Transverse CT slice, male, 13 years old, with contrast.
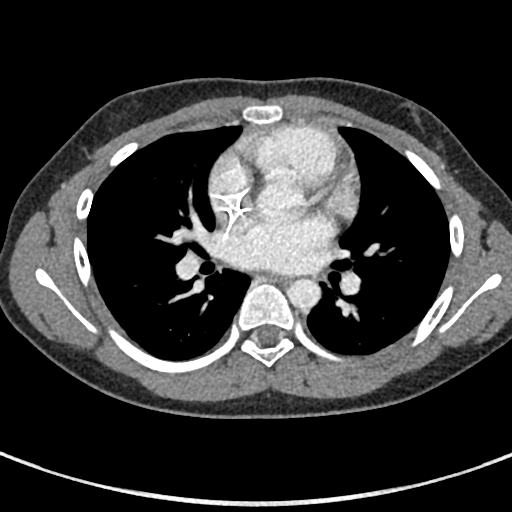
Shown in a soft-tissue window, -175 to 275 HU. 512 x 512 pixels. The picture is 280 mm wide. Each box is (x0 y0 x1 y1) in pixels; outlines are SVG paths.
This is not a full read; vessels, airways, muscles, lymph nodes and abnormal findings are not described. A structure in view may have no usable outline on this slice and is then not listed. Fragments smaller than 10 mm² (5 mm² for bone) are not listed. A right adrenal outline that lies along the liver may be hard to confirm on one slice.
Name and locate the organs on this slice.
Right lung at outline M231 126L238 127L237 136L209 164L205 179V195L213 215V227L209 229L202 222L194 206V172L187 186L186 212L181 207L177 209L178 216L186 218L190 225L181 223L168 235L158 231L151 239L185 247L173 265V278L177 282H190V287L187 291L175 293L164 304L166 306L205 292L207 278L225 270L246 276L249 284L231 321L208 349L184 359L159 357L128 334L100 292L88 254L90 209L106 179L135 152L165 136Z with a hole M208 291L214 295V298L196 321L195 318Z; (201 262 213 273). Heart at outline M287 122L314 124L339 133L353 155L360 184L355 215L341 234L332 260L320 271L308 275L237 267L217 259L209 248V239L216 228L208 189L215 162L247 131Z. Spinal canal: outline M268 324L280 328L281 337L276 344L271 346H263L256 341L254 334L258 327Z. Esophagus at outline M266 272L286 276H295L297 278L286 289H282L275 284L266 282L264 280V274Z. The left lung is at outline M343 128L366 132L402 156L439 199L449 231L447 265L431 304L408 331L371 353H341L329 349L308 326V317L319 305L327 288L334 292L333 303L341 315L348 320L360 321V308L351 298L360 292L362 279L353 265L346 269H336L333 265L340 260L352 263L355 260L352 251L343 247L340 241L360 210L362 195L356 154L341 133Z with a hole M373 241H378L382 250L392 246L395 249L385 257L374 255L365 258L361 252Z; (329 272 339 284). The bones are at outline M39 268L42 269L49 276L60 293L74 309L95 328L96 330L94 332L89 330L73 314L63 299L57 293L51 288L42 285L37 280L35 272Z; outline M76 238L81 242L84 247L89 263L90 272L86 284H84L81 280L75 263L73 246L74 240Z; outline M86 189H88L92 194L91 204L87 215L85 217L79 218L76 213L77 202L82 192Z; (110 143 137 165); outline M234 325L237 328L238 336L229 350L204 366L182 372H164L145 366L123 351L110 334V330L114 331L134 347L158 360L168 362H188L207 356L220 348L230 338L232 327Z; outline M264 284L273 286L286 300L293 319V323L289 329L267 322L248 329H242L240 326L239 319L245 298L255 287Z; outline M284 338L290 341L293 344V346L277 358L269 366L246 351H243L241 347L246 340H249L260 349L274 348Z; outline M252 106H278L281 109V116L278 119L269 123H253L245 119L243 116V110Z; outline M298 323L304 335L314 345L338 359H330L328 357L320 355L303 344L296 335L295 331L296 325Z; outline M407 151L418 156L431 169L439 182L440 186L438 188L435 187L412 163L406 154Z; outline M449 287H451L452 289L451 298L439 321L424 339L414 345L413 344L418 332V328L423 319L437 299Z; outline M494 274H498L501 277L500 282L494 288L487 289L478 294L466 306L458 318L448 328L441 332L439 330L440 328L448 322L486 280Z; outline M455 215L459 218L463 229V245L458 255H456L453 252L450 242V220Z. Skin surface at outline M208 76L260 81L304 76L344 78L393 92L434 114L477 163L510 194V343L456 377L406 401L355 413L290 419H209L146 409L94 389L41 353L1 315L0 309L1 236L18 197L56 151L107 102L140 88Z.